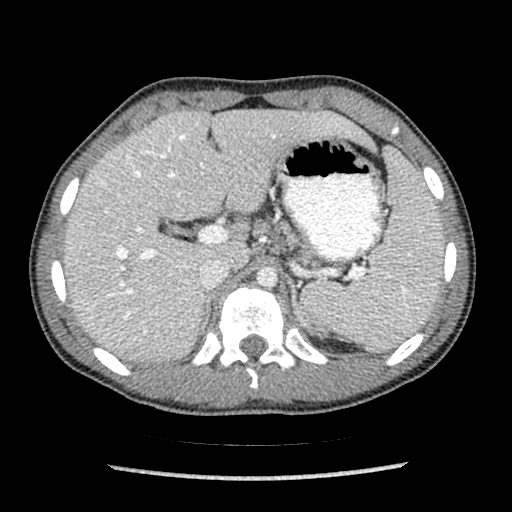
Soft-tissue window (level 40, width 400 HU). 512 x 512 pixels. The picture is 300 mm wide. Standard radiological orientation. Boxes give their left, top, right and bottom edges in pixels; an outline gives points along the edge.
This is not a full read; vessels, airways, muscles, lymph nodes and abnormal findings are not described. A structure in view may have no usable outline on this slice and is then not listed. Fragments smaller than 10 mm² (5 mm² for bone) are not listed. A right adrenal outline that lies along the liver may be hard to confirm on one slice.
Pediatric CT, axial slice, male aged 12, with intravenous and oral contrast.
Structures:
Liver at outline (184, 108) (210, 114) (241, 109) (332, 110) (364, 130) (373, 140) (378, 155) (340, 136) (304, 139) (289, 146) (278, 157) (264, 201) (257, 210) (241, 213) (224, 208) (210, 215) (180, 220) (160, 216) (157, 229) (166, 236) (196, 244) (241, 242) (248, 248) (249, 260) (237, 271) (222, 258) (207, 258) (200, 263) (198, 274) (204, 292) (204, 313) (186, 354) (170, 361) (124, 360) (114, 356) (87, 332) (71, 302) (64, 265) (68, 217) (84, 174) (95, 161) (144, 126). The right adrenal gland is at left=200, top=296, right=210, bottom=333. Pancreas: outline (248, 219) (263, 220) (270, 228) (281, 220) (285, 221) (300, 241) (321, 262) (321, 265) (319, 267) (313, 267) (310, 264) (304, 266) (302, 260) (295, 251) (279, 245) (264, 233) (260, 234) (256, 238) (250, 235) (246, 240) (233, 239) (228, 233) (229, 226) (235, 222). The spinal canal is at left=239, top=334, right=268, bottom=359. Stomach at outline (328, 137) (347, 141) (376, 168) (382, 180) (385, 222) (381, 237) (365, 255) (347, 264) (324, 261) (304, 243) (282, 207) (281, 185) (276, 173) (278, 159) (290, 147). The left adrenal gland is at outline (284, 273) (287, 274) (293, 280) (297, 292) (297, 302) (308, 322) (313, 326) (326, 329) (331, 336) (340, 336) (351, 341) (351, 343) (335, 338) (317, 338) (311, 335) (297, 323) (293, 314) (290, 290) (286, 282). Spleen: outline (384, 144) (400, 150) (423, 177) (441, 226) (444, 255) (442, 285) (421, 328) (402, 344) (376, 352) (311, 323) (303, 311) (300, 293) (315, 280) (332, 281) (347, 287) (355, 278) (369, 273) (369, 255) (384, 239) (392, 208) (387, 202) (388, 178) (382, 154). Skeleton: left=51, top=261, right=65, bottom=300; outline (76, 178) (78, 181) (78, 188) (70, 208) (64, 214) (60, 209) (60, 202) (66, 188); outline (95, 348) (100, 348) (111, 354) (126, 368) (129, 373) (126, 375) (119, 374) (103, 364) (95, 355); outline (210, 332) (215, 335) (220, 347) (209, 361) (205, 363) (196, 364) (193, 361) (205, 343) (206, 337); outline (246, 288) (266, 291) (273, 295) (278, 303) (283, 320) (281, 345) (291, 356) (292, 365) (283, 368) (276, 361) (262, 362) (260, 357) (268, 348) (268, 343) (257, 333) (250, 333) (239, 341) (238, 347) (247, 357) (244, 362) (239, 359) (228, 365) (221, 362) (224, 345) (219, 323) (223, 304) (231, 294); left=247, top=368, right=257, bottom=387; outline (292, 328) (296, 328) (303, 340) (326, 359) (324, 363) (315, 363) (302, 359) (286, 345) (286, 336); outline (417, 334) (420, 334) (422, 336) (422, 340) (411, 353) (397, 363) (392, 365) (387, 363) (394, 352) (401, 345); outline (427, 167) (435, 172) (441, 182) (443, 189) (443, 195) (441, 198) (436, 197) (432, 193) (424, 178) (424, 169); left=444, top=242, right=456, bottom=281. Outer skin contour at outline (310, 74) (349, 78) (384, 96) (426, 136) (457, 183) (473, 233) (475, 288) (465, 324) (447, 353) (426, 373) (393, 391) (352, 407) (308, 415) (171, 413) (132, 401) (67, 365) (48, 342) (36, 316) (28, 263) (42, 203) (55, 174) (69, 155) (121, 103) (152, 82) (179, 76) (265, 80).